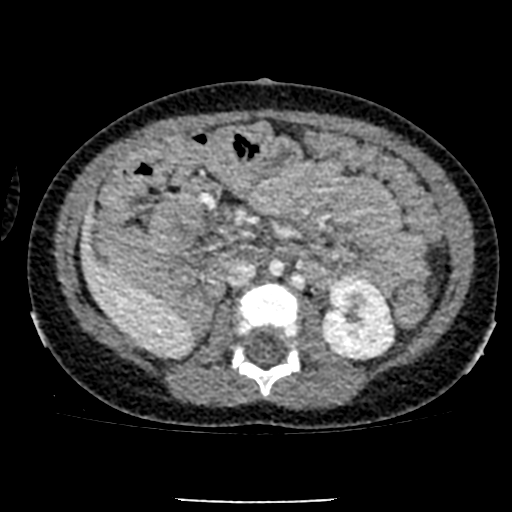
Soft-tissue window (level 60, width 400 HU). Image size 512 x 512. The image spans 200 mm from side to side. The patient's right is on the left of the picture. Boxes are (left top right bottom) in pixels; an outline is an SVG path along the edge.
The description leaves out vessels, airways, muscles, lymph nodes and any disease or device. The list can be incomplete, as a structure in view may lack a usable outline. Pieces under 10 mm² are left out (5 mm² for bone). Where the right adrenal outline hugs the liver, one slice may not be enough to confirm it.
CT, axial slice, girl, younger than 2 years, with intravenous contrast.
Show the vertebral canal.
Outline M264 329L275 330L281 334L284 339L283 356L279 361L272 364H262L257 362L251 357L247 350V344L251 335L257 330Z.
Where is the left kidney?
Outline M343 275L365 278L379 290L387 304L393 322L394 339L389 348L376 357L359 360L343 357L333 352L323 339V319L330 308L329 291L333 283Z.
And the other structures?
Liver: outline M91 202V237L97 259L117 277L151 294L182 318L194 341L192 351L185 358L169 359L140 346L114 324L94 298L84 277L80 259L82 227Z
Small bowel: outline M278 135L294 139L310 159L338 158L349 170L383 183L397 200L405 228L425 240L430 277L426 281H403L388 300L373 281L359 273H343L326 290L316 292L297 270H287L278 257H272L265 265L236 259L227 269L224 294L214 310L208 333L198 344L192 327L177 310L157 295L130 283L100 259L93 235L95 211L97 208L125 210L150 193L176 192L194 174L208 176L222 188L220 197L206 190L197 194L206 208L213 209L222 203H243L256 186L258 165Z
Large bowel: outline M264 119L269 121L274 137L255 167V186L243 200L235 197L210 171L200 166L178 187L168 186L162 190L151 187L141 200L129 207L114 209L98 204L97 195L102 182L111 169L131 152L191 130L248 124Z; outline M306 129L338 132L365 140L408 164L422 178L436 201L442 221L443 239L431 244L421 233L410 231L404 221L397 195L377 176L354 170L337 156L312 158L304 145Z; outline M410 281L419 282L428 290L432 298V305L427 315L419 324L412 328H404L397 323L394 317L392 298L395 292L403 284Z
Bone: outline M237 350L241 351L244 359L247 362L262 370H269L275 366L283 364L288 359L289 355L292 352H295L298 359V368L295 371L277 379L272 384L269 391L267 393H263L258 383L254 379L245 375L234 366L233 359Z; outline M267 284L281 286L295 299L297 310L295 330L292 334H288L281 326L273 324L255 325L242 331L241 325L244 319L240 309L242 298L250 290Z
Body surface (skin): outline M253 79L329 88L384 106L443 145L481 191L493 219L499 254L493 328L474 365L444 393L423 407L368 427L334 432H304L265 426L188 427L153 422L122 413L94 397L62 368L41 340L30 309L26 228L32 209L63 164L94 134L143 104L197 86Z